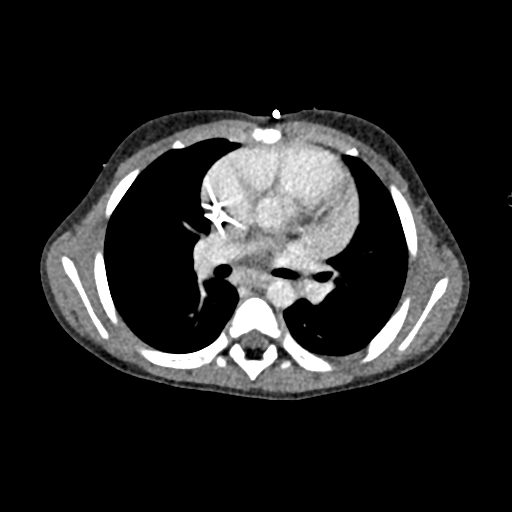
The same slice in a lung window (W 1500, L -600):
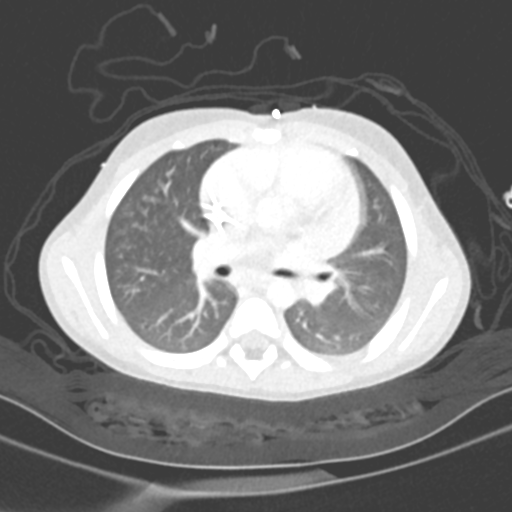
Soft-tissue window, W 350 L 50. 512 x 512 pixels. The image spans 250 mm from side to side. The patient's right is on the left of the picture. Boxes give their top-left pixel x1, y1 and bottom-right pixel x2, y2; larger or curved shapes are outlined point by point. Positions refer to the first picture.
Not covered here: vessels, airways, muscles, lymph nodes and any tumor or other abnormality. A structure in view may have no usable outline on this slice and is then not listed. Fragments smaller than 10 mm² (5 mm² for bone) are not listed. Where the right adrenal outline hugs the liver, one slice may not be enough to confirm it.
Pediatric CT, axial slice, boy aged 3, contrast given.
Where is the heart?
Outline [279, 142, 299, 142, 323, 148, 342, 162, 353, 179, 358, 202, 357, 227, 337, 253, 317, 259, 244, 253, 230, 246, 207, 219, 201, 203, 201, 188, 213, 164, 235, 150].
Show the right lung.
Outline [215, 137, 234, 142, 237, 147, 218, 159, 203, 178, 201, 206, 210, 222, 210, 230, 193, 248, 193, 267, 204, 278, 216, 266, 228, 265, 231, 268, 228, 279, 237, 291, 238, 302, 211, 343, 196, 351, 170, 353, 142, 341, 118, 313, 110, 294, 104, 263, 106, 227, 120, 200, 149, 163, 168, 150].
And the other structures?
Spinal canal: x1=242 y1=330 x2=264 y2=348
Left lung: outline [350, 159, 361, 161, 376, 176, 395, 207, 407, 251, 405, 278, 389, 316, 364, 345, 348, 353, 322, 353, 305, 347, 292, 334, 284, 313, 301, 300, 319, 306, 339, 286, 345, 289, 345, 296, 350, 297, 350, 284, 344, 272, 331, 261, 351, 244, 365, 222, 362, 186, 348, 162]
Esophagus: x1=240 y1=274 x2=261 y2=291
Bones: outline [64, 258, 67, 258, 73, 264, 89, 305, 106, 332, 105, 336, 103, 336, 98, 330, 78, 289, 64, 269, 62, 262]; outline [99, 255, 103, 260, 107, 286, 115, 315, 114, 319, 110, 318, 104, 309, 96, 286, 94, 276, 94, 263, 96, 257]; outline [132, 172, 136, 173, 135, 177, 113, 209, 110, 212, 108, 212, 106, 208, 114, 189, 126, 176]; outline [222, 335, 226, 338, 225, 345, 208, 362, 196, 367, 169, 367, 159, 365, 154, 363, 144, 355, 144, 351, 147, 350, 167, 354, 189, 354, 209, 346]; x1=174 y1=142 x2=182 y2=147; x1=218 y1=358 x2=224 y2=365; x1=230 y1=298 x2=279 y2=336; outline [235, 345, 237, 345, 241, 349, 243, 352, 243, 356, 247, 360, 261, 360, 266, 350, 272, 346, 275, 349, 276, 355, 275, 358, 268, 365, 252, 378, 231, 355, 231, 349]; x1=254 y1=129 x2=279 y2=142; x1=281 y1=362 x2=289 y2=368; outline [287, 336, 290, 337, 296, 344, 305, 351, 325, 362, 328, 368, 326, 370, 319, 371, 308, 369, 301, 365, 284, 345, 284, 340]; x1=348 y1=150 x2=355 y2=155; outline [406, 302, 407, 310, 405, 317, 401, 327, 394, 338, 387, 347, 378, 355, 371, 359, 367, 359, 370, 344, 373, 339]; outline [394, 189, 403, 197, 413, 219, 416, 237, 416, 247, 414, 251, 410, 249, 406, 240, 400, 215, 392, 195, 392, 191]; outline [444, 279, 447, 283, 445, 290, 427, 312, 409, 343, 404, 348, 402, 348, 401, 344, 415, 327, 426, 309, 434, 288, 441, 280]
Skin surface: outline [314, 109, 351, 114, 384, 130, 413, 165, 463, 255, 469, 278, 463, 312, 447, 340, 426, 361, 404, 373, 364, 387, 306, 399, 256, 399, 175, 387, 136, 377, 99, 359, 66, 332, 44, 294, 40, 277, 42, 254, 52, 233, 82, 199, 112, 153, 131, 132, 155, 118, 186, 110, 235, 110, 251, 116, 277, 118]